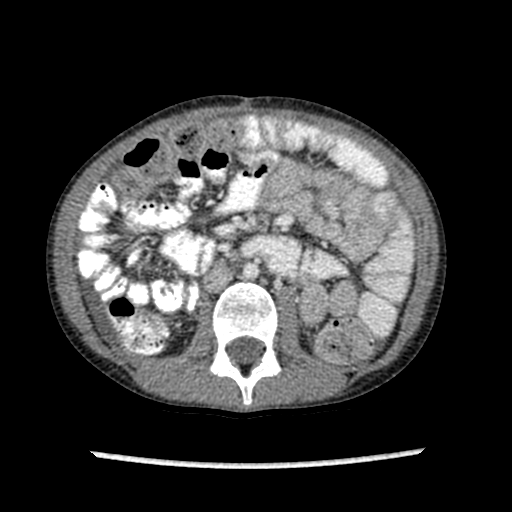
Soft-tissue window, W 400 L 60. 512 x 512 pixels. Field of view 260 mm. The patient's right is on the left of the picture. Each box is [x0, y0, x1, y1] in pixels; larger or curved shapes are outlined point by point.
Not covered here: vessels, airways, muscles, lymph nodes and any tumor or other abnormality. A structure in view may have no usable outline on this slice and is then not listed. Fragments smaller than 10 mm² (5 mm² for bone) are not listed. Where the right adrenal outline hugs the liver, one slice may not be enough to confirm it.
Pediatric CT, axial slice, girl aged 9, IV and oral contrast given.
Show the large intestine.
At [106, 294, 170, 353]; outline 218,116 234,116 242,123 241,134 232,148 208,145 196,156 176,154 169,174 142,197 127,195 112,182 111,173 118,158 135,141 162,134 176,124 186,121 208,124; [313, 317, 373, 365].
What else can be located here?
- Small intestine: outline 247,113 278,115 333,130 365,145 386,165 390,173 389,184 407,207 415,233 413,277 389,337 375,335 357,314 328,313 321,323 304,325 300,316 301,289 279,279 258,256 242,258 240,246 244,239 258,234 280,233 303,240 339,258 355,288 363,292 365,288 358,272 337,247 308,231 286,213 249,209 222,217 213,216 211,210 226,194 223,183 209,183 194,195 190,203 191,213 187,222 208,234 216,245 208,271 194,279 198,283 198,295 193,313 167,314 153,304 137,305 125,292 116,293 103,302 93,286 81,276 76,259 76,228 84,204 100,179 105,179 128,198 169,203 178,195 172,179 176,157 184,155 195,159 209,147 234,151 245,127 241,115 with a hole 116,211 120,212 125,227 131,233 155,233 161,255 192,277 146,280 127,277 108,251 120,236 105,230
- Skeleton: outline 241,282 259,286 268,293 273,302 277,325 271,348 280,369 274,375 261,377 254,384 248,404 244,403 242,391 234,379 219,376 210,369 218,351 213,328 216,304 226,289 with a hole 245,334 262,340 267,347 261,363 247,378 240,375 224,351 224,346 231,339
- Outer skin contour: outline 221,94 293,97 348,114 393,143 412,162 429,187 439,210 446,245 445,281 439,309 417,354 398,374 376,389 348,401 302,409 239,413 168,405 141,397 110,379 86,360 63,332 48,291 46,242 52,214 67,183 97,150 144,118 178,102